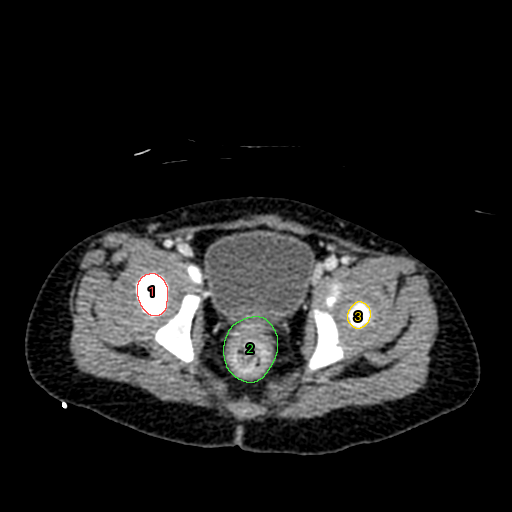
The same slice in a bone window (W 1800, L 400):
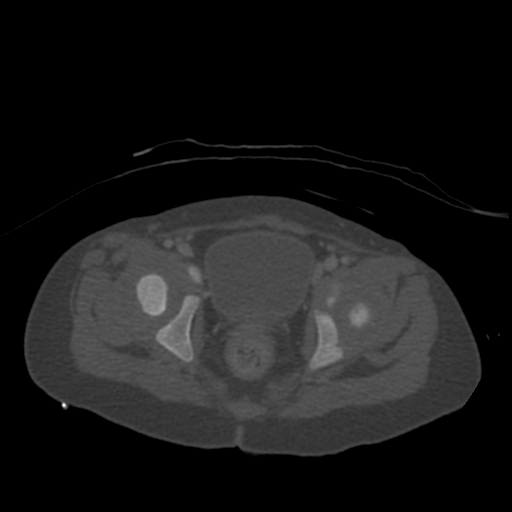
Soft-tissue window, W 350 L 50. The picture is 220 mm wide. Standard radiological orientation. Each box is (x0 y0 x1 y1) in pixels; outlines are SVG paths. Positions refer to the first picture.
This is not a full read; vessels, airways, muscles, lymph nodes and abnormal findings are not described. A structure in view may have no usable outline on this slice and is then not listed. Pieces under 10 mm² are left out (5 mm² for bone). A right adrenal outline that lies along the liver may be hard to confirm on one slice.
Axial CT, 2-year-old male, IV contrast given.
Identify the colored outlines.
1: right proximal femur
2: rectum
3: left proximal femur
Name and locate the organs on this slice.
Right proximal femur at (137 273 167 315); about 2.0 cm² on this slice. Urinary bladder at outline M250 231L292 236L306 244L313 253L307 290L301 303L288 317L276 314L227 317L212 304L204 265L206 249L219 238Z; about 14.9 cm² on this slice. The rectum is at outline M252 316L263 317L272 325L277 335V352L271 366L262 378L254 382H246L235 377L226 367L223 345L231 326L244 318Z; about 5.3 cm² on this slice. Left proximal femur: (347 301 370 328). Other bones: outline M187 295H193L199 298L197 307L190 322L189 338L193 353V358L190 361H184L165 348L155 338L157 331L166 325L179 312L182 302Z; (188 266 200 282); (310 310 342 369); (326 296 335 306). Outer skin contour at outline M240 196L282 197L318 206L397 243L431 268L453 294L476 345L479 371L466 399L450 412L393 437L332 453L300 455L198 447L167 441L63 403L37 383L26 360V327L44 280L68 250L88 236L120 222L205 200Z.